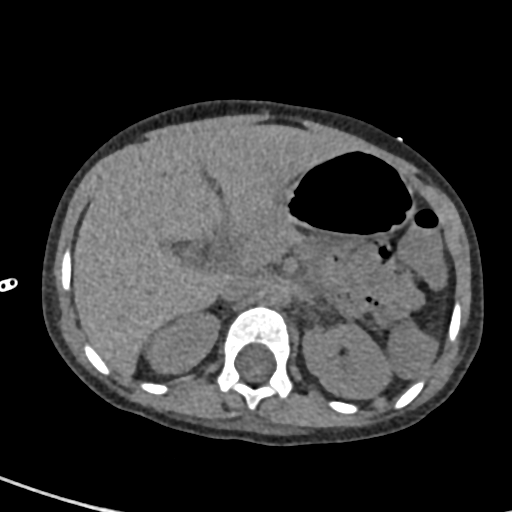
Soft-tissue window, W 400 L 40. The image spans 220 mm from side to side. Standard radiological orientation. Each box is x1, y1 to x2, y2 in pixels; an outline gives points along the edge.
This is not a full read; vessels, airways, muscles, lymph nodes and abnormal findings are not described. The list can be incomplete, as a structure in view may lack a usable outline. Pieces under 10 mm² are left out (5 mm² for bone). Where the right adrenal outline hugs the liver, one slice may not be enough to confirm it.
Axial CT image, 3 y, girl.
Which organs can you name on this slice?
Liver, right kidney, gallbladder, duodenum, pancreas, spinal canal, stomach, small intestine, left kidney and large intestine.
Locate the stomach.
Outline [355, 150, 365, 150, 383, 158, 405, 178, 414, 197, 413, 209, 405, 222, 381, 235, 356, 237, 308, 227, 290, 215, 289, 202, 301, 175, 318, 162].
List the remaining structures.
- Liver: outline [264, 126, 319, 134, 334, 138, 343, 147, 300, 169, 244, 219, 224, 219, 196, 237, 163, 238, 156, 243, 163, 255, 178, 256, 185, 268, 224, 274, 228, 279, 213, 302, 174, 315, 158, 325, 139, 347, 132, 374, 128, 377, 117, 374, 84, 330, 74, 287, 78, 239, 101, 184, 122, 163, 148, 148, 195, 136]
- Right kidney: outline [195, 312, 209, 312, 218, 319, 219, 330, 213, 345, 189, 371, 171, 375, 157, 373, 144, 355, 146, 341, 167, 323]
- Gallbladder: x1=158 y1=240 x2=208 y2=268
- Duodenum: outline [285, 189, 289, 189, 291, 192, 291, 196, 286, 203, 288, 218, 285, 223, 266, 225, 242, 234, 233, 234, 230, 231, 230, 227, 233, 224, 240, 223, 248, 219, 261, 209, 274, 196]
- Pancreas: x1=231 y1=226 x2=309 y2=274
- Spinal canal: x1=235 y1=344 x2=275 y2=382
- Small intestine: outline [313, 232, 352, 239, 388, 238, 396, 259, 421, 288, 425, 297, 424, 307, 381, 331, 372, 331, 344, 316, 325, 300, 300, 298, 292, 281, 300, 266, 296, 252, 311, 252, 309, 236]
- Left kidney: outline [341, 323, 354, 324, 366, 332, 390, 366, 391, 380, 375, 397, 338, 397, 326, 390, 306, 366, 302, 350, 304, 334, 316, 326]
- Large intestine: x1=387 y1=318 x2=439 y2=379; outline [426, 206, 433, 209, 439, 218, 447, 263, 448, 281, 446, 286, 439, 291, 434, 291, 426, 281, 405, 267, 397, 255, 398, 243, 408, 229, 412, 217, 419, 208]
- Bones: x1=62 y1=253 x2=70 y2=288; x1=85 y1=346 x2=107 y2=373; x1=142 y1=384 x2=166 y2=393; outline [259, 307, 277, 313, 283, 320, 288, 346, 285, 373, 291, 386, 284, 397, 275, 390, 270, 395, 261, 397, 251, 408, 246, 397, 233, 386, 225, 391, 222, 390, 218, 379, 224, 369, 225, 346, 232, 325, 241, 314] with a hole [263, 342, 274, 353, 277, 362, 276, 370, 270, 379, 271, 387, 252, 390, 242, 384, 237, 384, 238, 374, 233, 366, 237, 352, 245, 343]; x1=330 y1=402 x2=355 y2=413; x1=396 y1=383 x2=422 y2=407; x1=450 y1=305 x2=460 y2=339
- Skin surface: outline [218, 99, 296, 104, 364, 121, 420, 154, 444, 177, 461, 200, 471, 220, 481, 259, 481, 337, 458, 385, 423, 418, 388, 434, 337, 443, 272, 446, 205, 437, 167, 427, 109, 403, 73, 372, 56, 349, 44, 320, 41, 276, 52, 219, 69, 182, 100, 146, 128, 126, 171, 108]